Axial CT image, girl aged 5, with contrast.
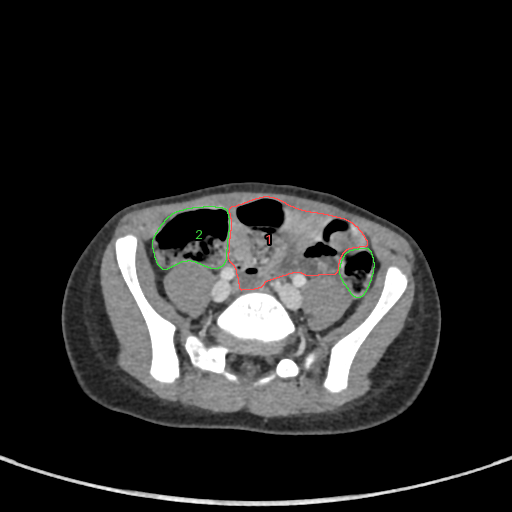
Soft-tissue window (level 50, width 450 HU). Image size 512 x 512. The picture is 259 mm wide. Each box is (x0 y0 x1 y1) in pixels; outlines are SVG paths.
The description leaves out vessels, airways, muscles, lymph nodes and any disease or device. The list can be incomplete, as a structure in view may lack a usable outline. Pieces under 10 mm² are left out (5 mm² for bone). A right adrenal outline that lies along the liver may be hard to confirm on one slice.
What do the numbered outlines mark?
1: small intestine
2: large intestine
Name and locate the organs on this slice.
Large intestine at outline M203 206L222 207L227 210L229 231L224 264L218 268H210L188 260L162 269L156 262L152 248V240L158 228L176 211Z; (339 248 374 297). The small intestine is at outline M263 196L277 198L302 210L344 218L358 227L367 245L347 249L335 274L293 272L268 280L261 287L241 290L236 270L228 259L229 208Z. Skeleton: outline M125 236H132L136 240L135 272L145 299L161 317L174 327L173 346L177 357L178 374L170 382L156 379L150 371L152 343L148 327L123 277L116 256V242Z; (186 337 226 373); outline M255 292L273 297L283 307L293 325L290 333L278 340L262 341L237 337L219 325L218 319L220 315L233 302L245 294Z; (226 374 233 379); (276 360 297 377); outline M390 268H396L403 274L406 279L405 288L360 344L349 367L345 387L339 391H331L326 387L325 381L332 349L340 340L358 327L372 312L380 298L386 274Z. Outer skin contour: outline M237 182L299 186L337 196L393 223L416 242L427 260L437 289L440 336L435 362L423 389L401 413L367 429L332 435L177 428L108 409L81 388L66 354L61 315L70 274L93 237L115 214L133 204Z.